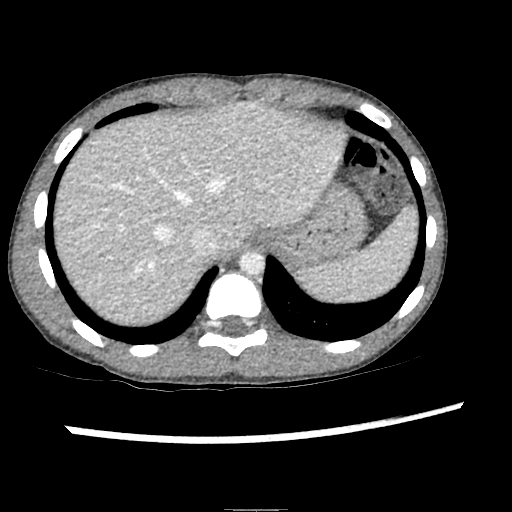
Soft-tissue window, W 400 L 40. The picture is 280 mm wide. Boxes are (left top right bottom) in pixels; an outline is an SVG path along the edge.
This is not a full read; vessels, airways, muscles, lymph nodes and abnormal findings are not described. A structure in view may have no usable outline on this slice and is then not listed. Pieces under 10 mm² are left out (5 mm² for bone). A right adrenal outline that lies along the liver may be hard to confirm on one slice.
CT, axial slice, 10 y, boy, IV contrast given.
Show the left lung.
Outline M351 112H358L380 126L407 158L424 209L423 264L416 285L384 323L358 337L325 341L297 335L278 322L262 292L267 258L273 257L297 287L320 304H361L377 300L398 287L410 269L420 238L419 204L402 162L382 139L349 125L346 117Z.
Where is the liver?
Outline M238 102L260 104L286 116L333 124L342 130L341 155L323 193L309 214L296 223L261 224L251 228L240 250L231 257L220 255V240L212 231L200 229L193 232L187 247L205 259L207 264L174 310L144 324H122L105 318L73 284L56 244V199L73 157L93 134L121 120L158 113L199 114Z.
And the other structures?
- Right lung: outline M64 163L50 213L53 247L67 283L75 295L98 318L122 328H147L159 324L175 314L192 295L202 277L209 270L216 268L215 276L207 288L205 302L193 320L179 334L158 343H127L100 333L73 311L56 280L46 250L49 194L53 180Z; outline M140 104L155 105L156 107L150 111L126 115L124 117H120L103 125L99 124L102 120L115 112Z
- Spinal canal: (222 316 245 337)
- Stomach: outline M335 179L353 188L363 202L367 225L359 247L347 255L333 259L299 265L286 262L263 242L262 231L267 227L294 226L305 220Z
- Spleen: outline M406 206L414 207L417 213L415 246L404 273L389 289L368 299L334 302L316 297L300 284L296 277L299 268L356 254L379 236Z
- Large intestine: outline M348 132L367 138L381 146L391 155L403 172L409 187L410 198L396 213L387 216L380 213L373 201L362 193L348 177L341 161Z
- Skeleton: (33 192 47 227); outline M40 249H42L45 252L51 266L54 279L53 287H51L48 284L39 266L38 252Z; outline M77 128L81 129L78 140L65 156L60 161L56 162L54 158L59 145L70 132Z; outline M73 320H78L91 328L100 337L103 345H95L82 337L73 326Z; (130 344 157 357); outline M259 329L265 330L267 334L265 341L262 344L248 346L244 348L238 355H232L219 346H201L199 344L200 338L208 332L218 334L223 337L237 338L243 337L248 334H252Z; (206 274 260 319); (325 340 359 353); outline M363 104H369L385 114L390 121V126L384 127L365 115L360 109V107Z; outline M419 286L423 287V293L419 301L409 312L402 317H399V312L403 304L409 295Z; (411 157 426 185); (426 216 436 247)
- Outer skin contour: outline M181 73L299 74L340 82L378 99L416 139L431 165L443 202L447 235L445 263L437 291L424 314L378 359L341 375L261 387L142 383L115 375L60 350L44 338L24 313L8 275V247L20 198L42 152L69 119L106 92L137 80Z